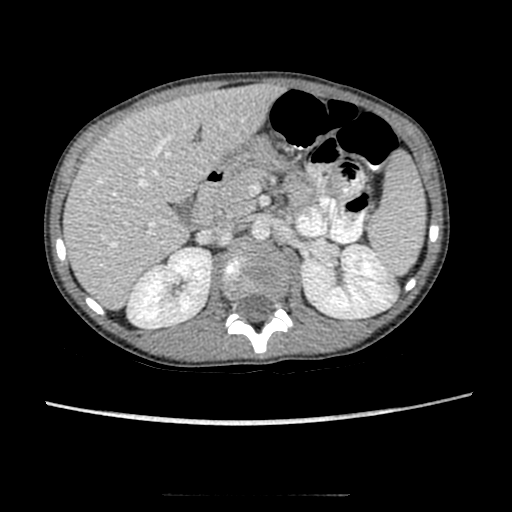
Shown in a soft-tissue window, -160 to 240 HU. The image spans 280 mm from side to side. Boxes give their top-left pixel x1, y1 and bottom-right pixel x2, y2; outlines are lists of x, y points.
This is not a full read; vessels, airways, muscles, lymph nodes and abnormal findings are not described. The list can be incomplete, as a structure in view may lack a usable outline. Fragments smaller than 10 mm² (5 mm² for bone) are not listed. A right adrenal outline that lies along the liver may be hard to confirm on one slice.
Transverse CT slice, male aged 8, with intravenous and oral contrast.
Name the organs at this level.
Liver, right kidney, gallbladder, duodenum, stomach, pancreas, spinal canal, large intestine, small intestine, left kidney and spleen.
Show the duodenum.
At x1=190 y1=204 x2=215 y2=229.
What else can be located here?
- Liver: outline [253, 84, 282, 87, 285, 91, 269, 105, 264, 119, 251, 135, 228, 149, 189, 194, 168, 204, 188, 229, 187, 240, 142, 270, 121, 306, 110, 309, 103, 305, 75, 274, 63, 231, 66, 200, 88, 154, 113, 127, 142, 108, 192, 94]
- Right kidney: outline [186, 246, 206, 249, 211, 255, 210, 281, 203, 307, 189, 319, 165, 327, 143, 328, 131, 323, 126, 307, 138, 280, 153, 266, 166, 265, 171, 254]
- Gallbladder: x1=173 y1=199 x2=193 y2=220
- Stomach: outline [250, 140, 262, 140, 274, 146, 286, 158, 289, 163, 289, 168, 280, 173, 266, 168, 254, 167, 244, 169, 232, 175, 217, 190, 209, 195, 204, 197, 198, 195, 197, 191, 199, 187, 220, 161, 232, 149]
- Pancreas: outline [253, 169, 266, 170, 270, 175, 267, 181, 251, 183, 247, 188, 247, 193, 258, 203, 257, 209, 245, 217, 227, 223, 220, 223, 218, 220, 218, 212, 210, 200, 210, 197, 233, 177]
- Spinal canal: x1=238 y1=295 x2=271 y2=323
- Large intestine: outline [292, 90, 353, 102, 368, 108, 393, 128, 398, 140, 395, 148, 379, 165, 374, 166, 333, 137, 325, 137, 303, 146, 289, 142, 269, 127, 267, 117, 274, 102]
- Small intestine: outline [327, 137, 333, 138, 344, 152, 364, 166, 373, 189, 373, 204, 363, 220, 360, 236, 345, 243, 337, 243, 325, 236, 314, 238, 298, 233, 290, 222, 283, 195, 284, 178, 319, 141]
- Left kidney: outline [353, 244, 368, 246, 376, 253, 396, 280, 399, 292, 396, 300, 379, 313, 364, 318, 337, 318, 324, 313, 309, 301, 302, 287, 301, 267, 307, 259, 334, 266, 340, 262, 343, 250]
- Spleen: outline [398, 148, 403, 149, 413, 161, 426, 201, 426, 226, 421, 247, 413, 264, 399, 276, 388, 268, 367, 232, 368, 221, 382, 200, 385, 159]
- Bones: x1=56 y1=239 x2=65 y2=259; x1=86 y1=298 x2=103 y2=313; outline [279, 309, 282, 309, 286, 313, 291, 320, 292, 324, 287, 328, 286, 331, 273, 332, 268, 338, 266, 342, 265, 351, 263, 352, 256, 352, 251, 341, 247, 336, 243, 334, 228, 333, 228, 326, 226, 325, 226, 321, 232, 314, 236, 314, 238, 316, 236, 318, 238, 320, 250, 326, 257, 334, 260, 334, 266, 325, 275, 316, 275, 312]; x1=406 y1=279 x2=415 y2=289; x1=430 y1=226 x2=438 y2=241
- Skin surface: outline [254, 71, 310, 75, 360, 90, 404, 112, 424, 130, 437, 153, 447, 192, 449, 237, 441, 269, 425, 297, 402, 323, 373, 344, 349, 355, 263, 365, 174, 367, 124, 351, 101, 336, 75, 312, 52, 278, 44, 244, 44, 211, 58, 160, 83, 126, 136, 94, 191, 76]